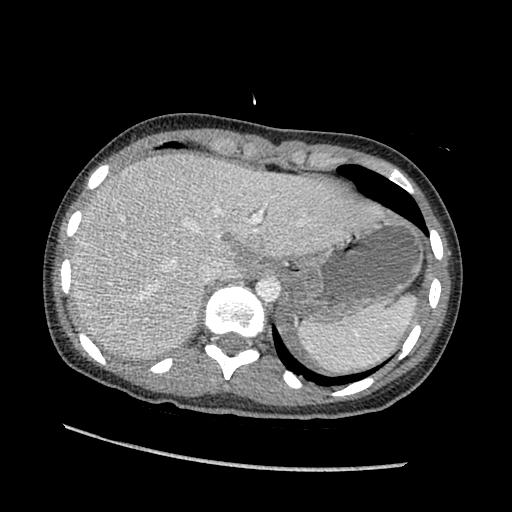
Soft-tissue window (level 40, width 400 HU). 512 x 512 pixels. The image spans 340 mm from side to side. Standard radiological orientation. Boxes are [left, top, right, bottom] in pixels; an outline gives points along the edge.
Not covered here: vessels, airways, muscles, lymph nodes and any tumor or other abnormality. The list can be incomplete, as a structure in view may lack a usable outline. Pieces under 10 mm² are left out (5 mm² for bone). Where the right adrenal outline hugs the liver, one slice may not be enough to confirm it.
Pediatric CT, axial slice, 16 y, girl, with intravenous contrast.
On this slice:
- Spinal canal: [219, 332, 245, 354]
- Left lung: outline 276,335 278,336 281,343 289,353 289,355 306,370 318,376 323,376 332,379 354,375 358,375 359,377 353,380 341,383 331,383 328,385 317,383 312,379 308,379 302,373 297,373 287,367 286,364 280,358 276,348; outline 343,166 360,166 382,176 404,190 413,199 419,209 419,213 423,219 424,228 419,227 407,217 361,191 351,179 339,171; 11.6 cm²
- Liver: outline 167,153 192,153 262,172 326,179 383,209 386,214 381,220 319,251 281,255 246,276 212,282 203,290 195,327 183,344 154,359 118,357 104,351 94,341 80,316 72,281 74,242 92,197 109,177 132,162; 163.6 cm²
- Spleen: outline 408,289 412,289 415,294 415,306 409,322 390,352 373,364 350,371 329,372 312,359 296,337 295,329 299,322 336,322 372,305 385,303; 25.0 cm²
- Stomach: outline 391,219 410,226 422,247 416,275 392,295 357,309 322,315 305,303 299,284 286,281 277,273 277,263 281,258 319,254; 37.8 cm²
- Bones: [61, 260, 70, 292]; [67, 211, 81, 235]; outline 81,334 87,337 99,350 105,363 101,363 94,359 84,349 79,338; outline 105,165 108,167 108,172 106,176 98,185 94,188 90,188 88,185 90,177 98,168; [151, 358, 172, 373]; [205, 286, 263, 336]; outline 207,345 214,345 228,357 235,357 240,352 250,349 256,351 258,353 258,357 252,362 238,366 232,372 230,377 226,379 223,375 222,369 218,362 207,354 205,350; [283, 371, 301, 388]; outline 367,378 371,378 372,382 366,388 358,392 343,396 333,395 334,392 342,390 355,382; outline 394,170 397,170 406,179 413,190 411,192 390,179 391,173; outline 416,325 420,327 420,333 416,342 403,357 399,358 402,352 404,342; [429, 279, 441, 307]; [430, 230, 443, 259]
- Skin surface: outline 180,112 211,114 278,128 362,136 396,150 424,174 441,198 453,224 461,254 462,284 459,308 447,344 429,374 411,392 378,411 339,419 248,419 140,401 81,375 62,359 50,336 42,291 44,252 58,207 81,170 112,139 144,120